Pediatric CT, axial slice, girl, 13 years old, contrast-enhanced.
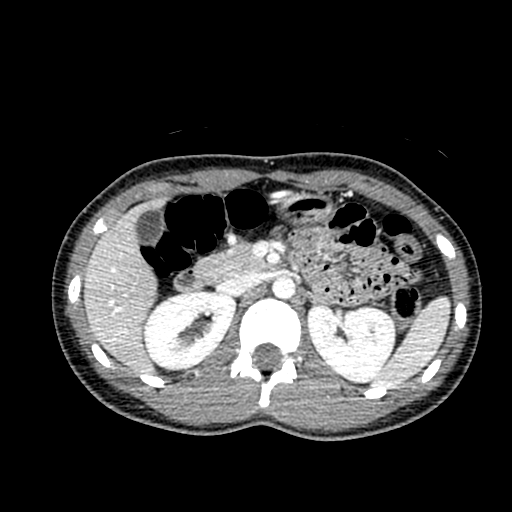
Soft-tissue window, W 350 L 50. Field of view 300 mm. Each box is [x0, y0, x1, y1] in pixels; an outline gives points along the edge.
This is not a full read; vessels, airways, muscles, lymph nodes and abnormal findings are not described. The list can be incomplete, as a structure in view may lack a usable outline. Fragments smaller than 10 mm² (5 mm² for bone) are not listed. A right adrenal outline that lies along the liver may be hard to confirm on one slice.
Structures:
[{"structure": "liver", "location": ["outline 159,197 169,199 160,207 144,210 135,221 137,250 156,281 155,300 141,333 143,349 155,373 142,374 119,361 98,340 86,313 83,288 88,261 101,236 132,208"]},
{"structure": "gallbladder", "location": ["outline 152,209 160,210 162,212 163,226 156,243 154,245 144,245 139,243 137,238 137,221 138,218 144,212"]},
{"structure": "large bowel", "location": ["outline 237,187 252,188 266,198 269,205 267,220 252,230 229,225 212,252 201,254 192,265 170,277 158,278 141,255 138,245 154,246 159,241 164,230 164,212 161,209 164,204 183,195 228,192", "outline 386,212 396,212 403,214 407,216 412,222 414,227 414,234 423,248 423,256 418,262 410,264 404,260 398,254 394,241 384,233 381,220 382,216", "outline 408,285 415,286 419,290 421,295 422,306 408,329 403,333 398,333 396,321 391,313 392,296 394,290 397,287"]},
{"structure": "right kidney", "location": ["outline 195,292 212,292 234,299 236,305 229,327 218,345 199,363 180,370 164,369 152,360 144,344 148,316 162,301 179,294"]},
{"structure": "duodenum", "location": ["outline 189,268 198,268 208,272 216,278 216,284 195,291 184,292 177,290 174,286 174,279 181,271"]},
{"structure": "pancreas", "location": ["outline 242,244 250,244 250,253 253,256 263,260 271,267 269,269 241,274 220,282 212,272 195,264 201,257 216,254"]},
{"structure": "vertebral canal", "location": ["outline 263,343 271,343 281,350 283,354 283,359 278,367 272,369 265,369 258,367 254,364 252,357 253,351 258,345"]},
{"structure": "stomach", "location": ["outline 305,194 321,194 327,197 333,204 333,210 329,217 316,223 307,225 291,225 282,221 278,215 278,208 281,203 292,197"]},
{"structure": "small bowel", "location": ["outline 348,201 367,207 369,216 377,225 378,238 406,264 420,268 423,281 420,284 396,285 387,297 362,305 312,305 317,298 303,277 291,267 286,237 295,227 328,220 337,206"]},
{"structure": "left adrenal", "location": ["[307, 291, 315, 301]"]},
{"structure": "left kidney", "location": ["outline 316,305 327,306 342,323 347,311 360,307 377,308 392,318 395,343 371,381 356,383 343,377 318,353 310,338 307,323 308,311"]},
{"structure": "spleen", "location": ["outline 444,295 451,303 450,315 445,335 435,354 401,385 395,388 371,386 424,308 435,298"]},
{"structure": "bone", "location": ["[68, 276, 80, 302]", "[92, 344, 110, 367]", "[94, 219, 106, 233]", "[140, 375, 163, 387]", "outline 269,298 287,304 296,313 300,323 300,336 295,350 285,354 294,361 296,376 291,383 278,382 270,390 269,403 262,407 259,404 261,386 267,383 283,364 285,355 280,348 271,342 264,342 258,344 250,353 251,366 259,372 261,376 259,380 250,376 242,377 239,372 234,377 230,374 231,365 239,354 237,350 241,347 239,330 244,314 255,303", "[364, 387, 386, 398]", "[421, 359, 440, 382]", "[437, 235, 454, 257]", "[455, 303, 466, 327]"]},
{"structure": "body surface (skin)", "location": ["outline 296,152 343,152 383,162 414,182 463,231 475,255 481,279 481,330 473,358 454,391 435,409 402,427 339,440 306,438 260,424 211,435 184,433 133,421 103,405 70,368 52,320 52,271 60,243 76,215 114,179 149,160 184,154 273,157"]}]